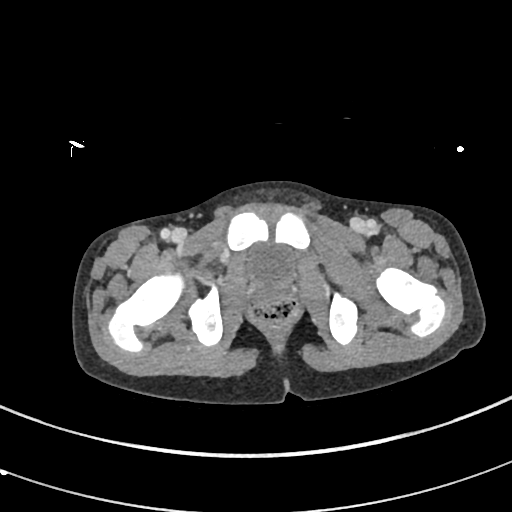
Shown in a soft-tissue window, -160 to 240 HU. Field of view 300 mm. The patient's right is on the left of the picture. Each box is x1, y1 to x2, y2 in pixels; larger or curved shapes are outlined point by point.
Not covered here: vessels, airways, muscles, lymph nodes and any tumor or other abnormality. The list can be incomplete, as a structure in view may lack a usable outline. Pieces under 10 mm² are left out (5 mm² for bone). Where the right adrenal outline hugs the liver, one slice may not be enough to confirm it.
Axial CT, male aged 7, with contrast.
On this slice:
[{"structure": "urinary bladder", "location": ["x1=247 y1=242 x2=295 y2=286"]},
{"structure": "rectum", "location": ["x1=248 y1=294 x2=299 y2=334"]},
{"structure": "right proximal femur", "location": ["outline [170, 274, 180, 274, 184, 280, 183, 288, 175, 303, 156, 320, 146, 325, 135, 323, 132, 325, 133, 333, 141, 344, 138, 351, 131, 351, 119, 346, 109, 331, 110, 322, 118, 307, 151, 278]"]},
{"structure": "left proximal femur", "location": ["outline [389, 268, 401, 270, 416, 280, 433, 286, 437, 290, 435, 293, 442, 300, 444, 311, 440, 323, 431, 332, 425, 335, 415, 334, 411, 327, 421, 319, 420, 310, 418, 308, 411, 313, 407, 313, 397, 309, 388, 303, 379, 292, 376, 279, 381, 272]"]},
{"structure": "other bones", "location": ["x1=189 y1=286 x2=222 y2=346", "x1=228 y1=212 x2=268 y2=250", "x1=275 y1=213 x2=309 y2=248", "x1=329 y1=293 x2=357 y2=344"]},
{"structure": "skin surface", "location": ["outline [270, 180, 298, 182, 346, 198, 422, 206, 442, 215, 455, 228, 465, 246, 481, 297, 485, 322, 478, 341, 446, 363, 386, 387, 333, 399, 292, 397, 265, 405, 218, 405, 159, 399, 107, 385, 86, 373, 74, 351, 72, 299, 78, 267, 94, 240, 122, 224, 184, 210, 230, 188]"]}]